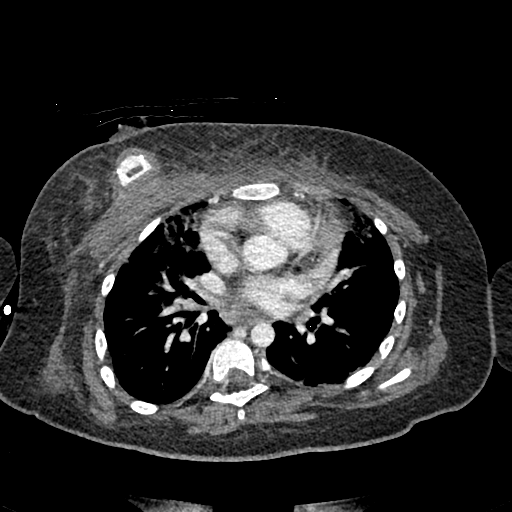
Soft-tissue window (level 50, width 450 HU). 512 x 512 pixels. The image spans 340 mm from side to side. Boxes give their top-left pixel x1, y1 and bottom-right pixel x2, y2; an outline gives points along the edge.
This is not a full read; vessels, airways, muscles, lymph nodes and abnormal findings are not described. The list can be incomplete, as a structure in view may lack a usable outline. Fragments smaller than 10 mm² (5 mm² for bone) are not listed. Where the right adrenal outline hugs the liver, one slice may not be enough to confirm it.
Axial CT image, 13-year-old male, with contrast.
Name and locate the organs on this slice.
Vertebral canal at x1=230 y1=370 x2=247 y2=386. Right lung at outline [158, 227, 162, 228, 171, 244, 175, 242, 179, 228, 195, 234, 197, 241, 194, 247, 181, 237, 179, 240, 187, 251, 200, 252, 209, 266, 206, 271, 191, 276, 179, 274, 178, 280, 184, 287, 181, 290, 170, 283, 164, 272, 161, 273, 156, 285, 164, 296, 158, 315, 171, 318, 168, 326, 178, 326, 177, 332, 167, 335, 163, 351, 167, 353, 170, 350, 176, 337, 182, 343, 192, 339, 191, 326, 186, 325, 190, 316, 194, 318, 191, 324, 199, 327, 214, 311, 228, 328, 225, 336, 209, 352, 197, 381, 183, 395, 167, 403, 139, 399, 120, 384, 104, 327, 106, 299, 119, 270]; area 55.5 cm². The left lung is at outline [358, 218, 371, 221, 391, 252, 399, 286, 393, 319, 364, 365, 341, 381, 306, 385, 282, 373, 268, 361, 266, 350, 275, 337, 273, 325, 278, 321, 291, 324, 305, 335, 308, 344, 312, 344, 316, 338, 307, 323, 317, 319, 319, 325, 330, 326, 334, 322, 325, 308, 316, 311, 312, 307, 349, 276, 351, 271, 347, 267, 338, 268, 339, 257, 344, 238, 354, 229]; area 49.4 cm². Heart: outline [273, 202, 295, 204, 311, 217, 336, 224, 342, 230, 329, 281, 310, 304, 289, 317, 272, 315, 239, 294, 211, 264, 201, 242, 203, 224, 215, 211, 224, 207]; area 51.8 cm². The esophagus is at x1=232 y1=311 x2=254 y2=328; area 1.5 cm². The bone is at x1=96 y1=330 x2=105 y2=357; x1=100 y1=367 x2=113 y2=386; x1=102 y1=275 x2=113 y2=293; x1=132 y1=401 x2=155 y2=413; x1=140 y1=220 x2=158 y2=239; outline [257, 384, 262, 384, 266, 388, 260, 393, 251, 397, 240, 406, 233, 403, 215, 401, 211, 398, 211, 396, 214, 393, 228, 395, 235, 392, 248, 390]; x1=212 y1=340 x2=253 y2=380; x1=234 y1=184 x2=277 y2=199; x1=238 y1=411 x2=243 y2=418; x1=262 y1=360 x2=268 y2=369; outline [364, 368, 371, 368, 371, 374, 357, 385, 348, 387, 348, 379, 353, 374]; x1=375 y1=219 x2=385 y2=232; x1=380 y1=336 x2=393 y2=357; x1=381 y1=368 x2=409 y2=387; x1=394 y1=260 x2=405 y2=277; x1=394 y1=302 x2=405 y2=321. Body surface (skin): outline [133, 120, 321, 126, 368, 136, 406, 153, 436, 177, 460, 205, 477, 235, 487, 263, 495, 268, 510, 262, 511, 368, 494, 369, 479, 392, 462, 407, 426, 419, 391, 439, 349, 449, 310, 451, 255, 461, 170, 459, 111, 447, 53, 427, 1, 402, 0, 345, 4, 328, 4, 313, 0, 307, 1, 239, 13, 244, 19, 240, 40, 191, 67, 160, 105, 139, 119, 125].